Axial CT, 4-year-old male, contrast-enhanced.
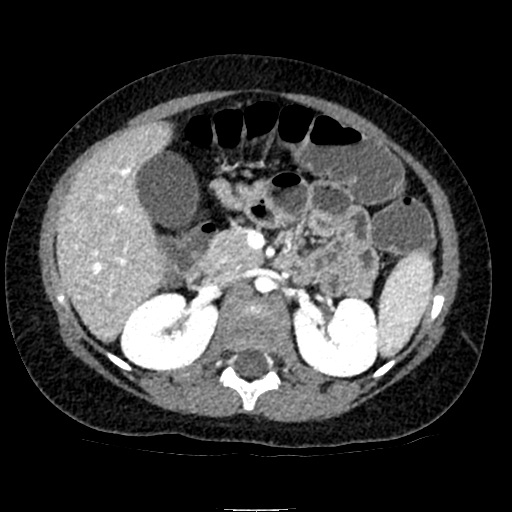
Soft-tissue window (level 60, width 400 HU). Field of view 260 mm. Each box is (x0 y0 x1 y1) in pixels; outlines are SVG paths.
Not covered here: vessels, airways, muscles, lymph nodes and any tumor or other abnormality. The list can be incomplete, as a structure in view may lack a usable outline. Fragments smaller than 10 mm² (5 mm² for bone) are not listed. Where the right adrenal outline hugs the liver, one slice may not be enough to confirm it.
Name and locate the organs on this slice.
| Structure | Location |
|---|---|
| Vertebral canal | outline M246 348H257L265 354L266 366L264 370L259 374L247 375L238 369L236 365V357L242 350Z |
| Liver | outline M160 121L171 125L172 135L164 146L138 163L132 175V189L153 228L164 276L159 286L130 312L116 337L105 342L84 322L64 286L57 257L60 213L76 175L97 151L131 130Z |
| Gallbladder | outline M159 151L170 152L182 158L195 177L198 192L197 207L192 219L180 227H168L152 219L141 206L135 193L134 175L138 166L149 155Z |
| Spleen | outline M418 252L427 253L433 267L431 290L425 309L404 345L392 355L383 356L378 348L379 306L383 288L396 265Z |
| Pancreas | outline M233 229L246 231L249 246L262 253V260L260 263L250 268L232 271H218L213 265L205 261L204 256L218 234Z |
| Duodenum | outline M198 262H204L210 265L214 271L211 280L204 287L193 289L188 287L186 283V277L191 268Z; outline M286 256L301 257L308 262L311 268V276L307 283L298 284L293 280L292 276L288 272L272 266V261L275 258Z |
| Small bowel | outline M279 171L296 173L308 182L324 179L342 186L352 200L366 210L369 217L367 236L378 259L373 290L368 297L331 295L322 290L305 255L323 247L326 239L312 233L303 221L278 228L264 227L243 212L226 207L208 187L217 178L231 183H250Z |
| Large bowel | outline M205 209L211 211V218L218 227L217 231L203 255L186 273L182 284L176 288H163L161 285L166 277V270L159 244V236L179 237L198 223V213Z; outline M257 99L272 100L281 105L296 102L379 139L402 163L405 191L428 209L436 234L435 247L408 254L376 247L370 238V220L391 202L360 203L346 186L296 165L292 155L279 145L274 135L244 144L233 151L218 147L200 149L183 139L182 127L192 114L209 113L219 107H239Z |
| Right kidney | outline M166 293L182 296L185 309L214 306L217 320L206 346L190 363L172 369L143 367L125 355L121 335L129 316L140 304Z |
| Left kidney | outline M349 298L362 300L373 311L376 354L373 363L359 373L350 376L330 375L312 367L302 357L296 340L293 314L300 308L312 309L315 312L316 327L329 339L327 326L338 304Z |
| Bone | (108 354 130 369); outline M228 367L232 368L235 374L240 379L248 383L260 380L269 372L272 371L279 379V383L276 389H269L261 393L256 398L253 407L248 410L244 408L243 399L239 393L235 389L229 386H225L223 382L220 380L222 373Z; (374 361 394 376); (431 295 443 318) |
| Body surface (skin) | outline M220 54L296 59L339 72L375 88L409 110L434 134L467 181L489 244V317L481 354L467 385L453 404L423 429L389 441L306 449L202 441L176 435H116L88 427L65 414L41 392L30 375L14 338L1 288V261L8 234L30 180L63 135L116 90L162 68Z |